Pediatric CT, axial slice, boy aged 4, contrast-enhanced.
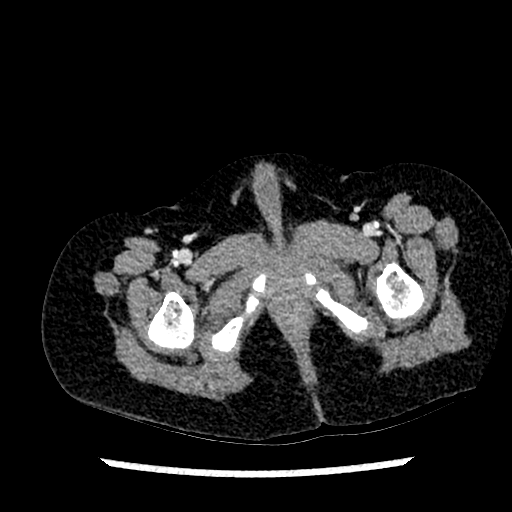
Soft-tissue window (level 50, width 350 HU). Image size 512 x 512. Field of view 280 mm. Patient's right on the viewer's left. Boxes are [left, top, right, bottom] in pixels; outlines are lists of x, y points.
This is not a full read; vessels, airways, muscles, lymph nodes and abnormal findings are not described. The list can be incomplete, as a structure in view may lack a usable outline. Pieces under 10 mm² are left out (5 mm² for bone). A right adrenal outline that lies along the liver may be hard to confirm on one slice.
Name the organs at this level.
Right proximal femur and left proximal femur.
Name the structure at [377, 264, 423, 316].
Left proximal femur.
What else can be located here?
- Right proximal femur: [149, 293, 192, 347]
- Other bones: outline 236,317 242,318 242,324 239,329 234,345 228,351 221,351 219,349 214,348 212,345 212,337 232,319; [246, 296, 258, 312]; [253, 274, 265, 292]; [306, 274, 315, 284]; outline 321,289 327,292 329,297 333,301 345,306 360,317 364,318 367,322 365,329 355,332 348,328 329,308 325,306 316,297 316,294
- Outer skin contour: outline 280,153 300,155 354,172 395,163 426,164 457,176 479,195 510,236 511,271 510,298 493,349 477,381 457,395 376,423 324,427 260,441 187,433 143,423 85,405 67,394 48,363 41,329 48,282 68,241 82,227 101,216 115,212 142,212 170,204 236,160